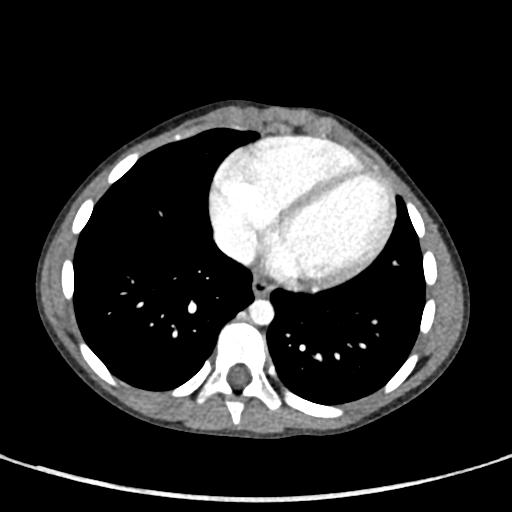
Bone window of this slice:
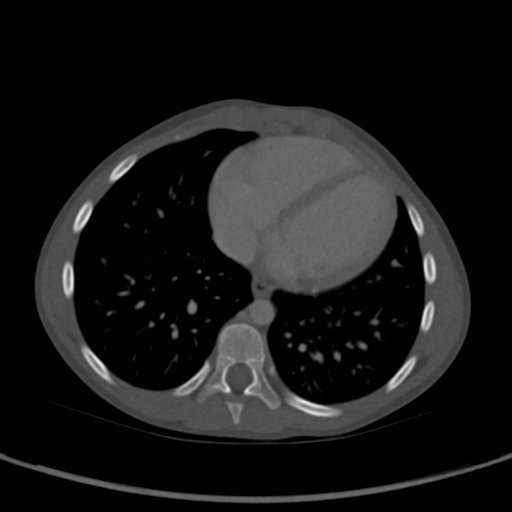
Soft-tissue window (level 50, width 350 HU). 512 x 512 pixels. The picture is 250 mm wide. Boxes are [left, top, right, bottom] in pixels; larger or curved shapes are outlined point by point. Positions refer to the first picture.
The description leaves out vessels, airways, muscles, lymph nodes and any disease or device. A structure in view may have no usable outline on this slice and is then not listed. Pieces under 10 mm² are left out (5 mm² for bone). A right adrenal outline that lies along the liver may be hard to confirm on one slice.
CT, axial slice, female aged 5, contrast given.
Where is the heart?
Outline 275,136 308,136 339,144 379,175 391,190 394,218 385,242 370,262 339,283 315,290 288,287 229,254 216,237 210,214 210,191 218,169 234,151; about 52.5 cm² on this slice.
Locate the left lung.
Outline 400,201 417,237 423,271 423,308 409,352 397,370 366,395 336,403 307,399 282,380 272,358 268,329 277,311 272,294 282,290 315,297 343,286 366,271 383,252 394,231 with a hole 316,350 324,355 321,364 309,355 310,351; about 40.0 cm² on this slice.
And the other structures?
- Spinal canal: [227, 364, 249, 388]
- Right lung: outline 218,128 256,134 255,138 233,148 217,164 207,188 211,239 224,256 251,275 252,299 219,328 211,352 188,379 168,389 139,387 108,368 87,343 78,324 74,305 74,257 80,235 94,207 141,158 163,146 with a hole 191,299 198,305 197,312 191,316 185,308 with a hole 171,323 178,327 178,336 174,340 169,327; about 72.6 cm² on this slice
- Esophagus: [253, 279, 269, 296]
- Skeleton: [61, 261, 73, 298]; [72, 200, 92, 233]; outline 83,344 104,365 114,382 112,384 100,377 85,360 81,351 81,346; [108, 154, 137, 182]; outline 207,361 209,363 210,369 202,382 195,389 186,395 174,395 173,392 191,379; outline 234,323 248,324 261,336 265,354 261,370 280,403 275,409 271,409 255,395 244,395 243,391 251,383 253,377 249,367 242,361 237,361 231,365 226,373 225,380 230,387 230,393 217,390 208,396 202,404 196,400 216,370 220,334 226,326; [227, 402, 243, 423]; outline 288,392 309,402 335,408 339,410 341,413 333,417 318,417 307,414 291,406 286,401; outline 414,355 417,358 411,371 399,385 390,391 386,391 386,386 389,381 405,362; [408, 204, 424, 236]; [421, 300, 434, 332]; [423, 252, 436, 284]
- Outer skin contour: outline 225,100 322,109 365,131 391,153 431,203 461,259 469,291 469,318 454,358 441,375 416,397 351,431 331,436 245,439 184,433 147,423 116,407 93,390 60,354 40,317 36,301 40,253 57,216 77,188 110,155 158,124 187,110